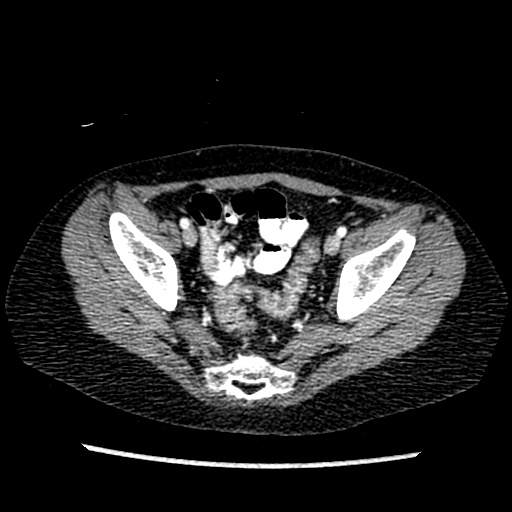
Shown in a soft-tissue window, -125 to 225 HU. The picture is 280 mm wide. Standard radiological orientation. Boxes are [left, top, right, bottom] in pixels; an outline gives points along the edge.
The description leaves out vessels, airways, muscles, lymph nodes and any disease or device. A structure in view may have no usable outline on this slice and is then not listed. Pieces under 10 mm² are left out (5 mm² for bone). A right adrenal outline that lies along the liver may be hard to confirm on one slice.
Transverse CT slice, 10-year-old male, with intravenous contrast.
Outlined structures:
- Small intestine: outline 257,187 273,187 282,192 287,198 288,210 306,218 307,230 291,248 289,260 279,271 260,273 248,269 226,284 214,283 202,270 198,229 185,212 184,202 193,192 209,191 225,204 232,192
- Large intestine: outline 315,235 320,238 319,257 297,308 291,315 282,319 274,319 246,298 214,299 212,297 213,288 230,286 236,282 277,289 282,284 302,241
- Rectum: [213, 300, 255, 335]
- Bones: outline 116,212 125,215 147,238 166,251 174,261 177,271 178,297 172,310 167,310 157,304 120,259 112,241 109,225 110,217; outline 238,355 247,357 257,356 269,364 265,366 267,369 245,373 242,376 243,378 247,380 257,380 262,377 268,378 269,383 276,388 283,389 284,386 279,383 279,378 269,371 271,367 280,370 291,368 295,373 295,379 290,386 291,389 283,393 273,393 267,397 247,399 227,393 225,389 214,389 209,387 208,385 211,384 218,388 225,382 228,376 225,375 214,380 207,374 206,368 215,366 217,362 226,366 237,360 239,358 with a hole 233,379 247,382 264,381 266,386 254,394 247,395 230,383; outline 401,229 412,236 415,242 400,272 374,304 368,306 369,309 349,319 341,319 336,308 339,280 344,265 354,256 385,243
- Skin surface: outline 223,144 287,146 342,154 411,178 449,203 481,242 507,292 495,344 476,383 447,401 350,429 285,437 205,431 149,420 96,401 32,368 18,349 4,298 14,265 44,215 73,187 113,166